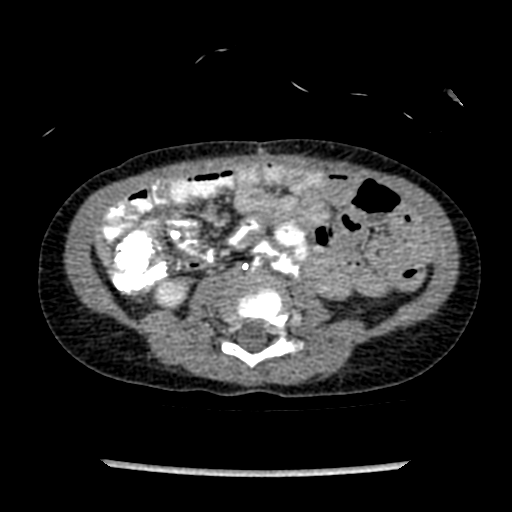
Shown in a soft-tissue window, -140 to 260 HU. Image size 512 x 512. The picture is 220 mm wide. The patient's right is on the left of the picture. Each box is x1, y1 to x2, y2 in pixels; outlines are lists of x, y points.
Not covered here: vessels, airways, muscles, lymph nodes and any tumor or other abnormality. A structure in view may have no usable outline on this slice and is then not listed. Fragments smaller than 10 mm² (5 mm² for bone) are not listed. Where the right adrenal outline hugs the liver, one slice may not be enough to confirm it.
CT, axial slice, 2-year-old male, with intravenous and oral contrast.
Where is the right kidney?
At x1=157 y1=280 x2=190 y2=306.
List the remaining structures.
- Liver: x1=96 y1=234 x2=112 y2=267
- Small intestine: outline [264, 161, 364, 173, 383, 180, 407, 196, 425, 214, 430, 229, 427, 266, 420, 285, 410, 291, 394, 287, 380, 297, 355, 289, 344, 299, 323, 297, 302, 282, 310, 247, 307, 225, 292, 214, 255, 209, 242, 211, 217, 241, 224, 260, 221, 265, 210, 269, 185, 269, 181, 252, 166, 233, 164, 212, 233, 194, 240, 183, 238, 168]
- Large intestine: outline [213, 170, 233, 170, 237, 176, 236, 186, 227, 193, 190, 204, 152, 209, 141, 218, 142, 221, 150, 216, 161, 218, 164, 238, 179, 257, 181, 268, 138, 295, 119, 292, 108, 274, 115, 262, 115, 251, 101, 231, 103, 212, 122, 196, 142, 186, 183, 174]; outline [249, 212, 287, 217, 305, 229, 308, 240, 307, 254, 298, 277, 283, 277, 255, 267, 248, 250, 232, 247, 223, 242]
- Bones: outline [282, 336, 287, 342, 300, 342, 302, 344, 301, 349, 294, 352, 289, 351, 279, 356, 264, 358, 252, 366, 250, 366, 237, 356, 227, 354, 222, 350, 222, 344, 224, 342, 229, 342, 239, 346, 250, 354, 256, 354, 274, 344]; x1=238 y1=289 x2=287 y2=327
- Skin surface: outline [290, 138, 342, 142, 392, 158, 431, 180, 467, 218, 479, 249, 479, 292, 463, 332, 438, 362, 408, 381, 356, 395, 321, 398, 219, 396, 160, 390, 112, 379, 78, 361, 60, 344, 40, 304, 39, 255, 54, 215, 79, 186, 106, 169, 159, 148, 202, 141]